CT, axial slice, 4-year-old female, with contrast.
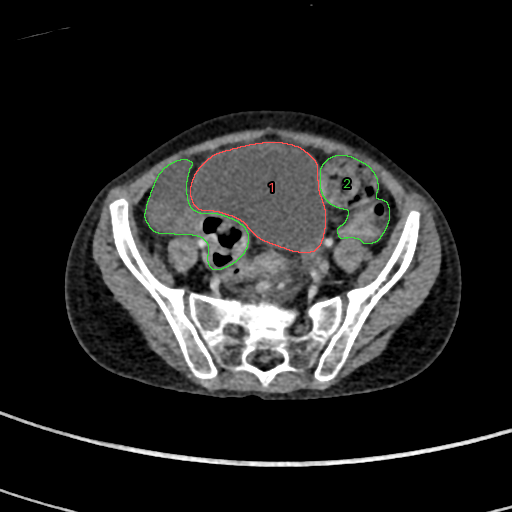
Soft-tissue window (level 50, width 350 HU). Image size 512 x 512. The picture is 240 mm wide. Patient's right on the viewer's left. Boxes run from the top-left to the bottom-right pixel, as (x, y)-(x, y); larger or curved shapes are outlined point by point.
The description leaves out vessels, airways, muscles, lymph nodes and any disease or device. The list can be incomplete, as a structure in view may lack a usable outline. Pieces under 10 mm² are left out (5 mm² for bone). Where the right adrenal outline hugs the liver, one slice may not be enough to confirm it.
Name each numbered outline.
1: urinary bladder
2: large intestine
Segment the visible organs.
- Large intestine: outline (180, 159) (192, 162) (186, 182) (190, 206) (201, 213) (217, 213) (232, 218) (242, 224) (248, 233) (244, 253) (235, 262) (221, 269) (212, 269) (209, 266) (208, 245) (201, 237) (158, 233) (145, 220) (146, 204) (158, 174) (168, 164); outline (335, 155) (351, 156) (365, 163) (377, 178) (376, 197) (387, 202) (389, 220) (384, 232) (375, 242) (363, 243) (357, 238) (338, 236) (337, 228) (345, 221) (348, 211) (330, 204) (320, 189) (320, 168) (328, 158)
- Urinary bladder: outline (262, 142) (298, 146) (317, 164) (325, 228) (321, 243) (314, 251) (292, 251) (264, 241) (239, 219) (218, 211) (198, 209) (192, 202) (192, 179) (208, 158) (225, 150)
- Rectum: outline (269, 249) (275, 249) (289, 259) (290, 269) (287, 274) (281, 276) (271, 276) (264, 272) (255, 279) (239, 281) (232, 285) (227, 285) (221, 279) (220, 274) (223, 271) (236, 264) (244, 257) (256, 256)
- Skeleton: outline (120, 199) (127, 203) (128, 225) (139, 256) (162, 285) (183, 290) (183, 313) (212, 363) (215, 359) (213, 350) (191, 314) (191, 294) (235, 301) (241, 306) (267, 305) (282, 311) (292, 310) (296, 314) (287, 333) (296, 337) (314, 328) (309, 311) (315, 304) (338, 297) (341, 303) (339, 321) (316, 354) (313, 366) (304, 374) (279, 371) (265, 385) (246, 369) (233, 373) (222, 368) (212, 377) (198, 377) (188, 364) (160, 305) (117, 250) (110, 205) with a hole (228, 323) (241, 324) (247, 335) (241, 341) (232, 340) (224, 331) with a hole (269, 345) (284, 357) (281, 364) (262, 371) (248, 362) (253, 350); outline (412, 211) (419, 214) (418, 229) (415, 248) (408, 266) (369, 311) (335, 374) (330, 379) (319, 380) (315, 373) (320, 359) (346, 317) (350, 302) (347, 294) (354, 289) (369, 285) (378, 277) (392, 256) (406, 220)
- Outer skin contour: outline (267, 108) (310, 112) (348, 127) (389, 156) (435, 201) (453, 235) (461, 269) (459, 311) (445, 347) (422, 372) (394, 387) (362, 395) (309, 401) (192, 395) (146, 385) (102, 367) (76, 338) (68, 318) (64, 292) (70, 248) (91, 203) (115, 177) (183, 130) (221, 114)